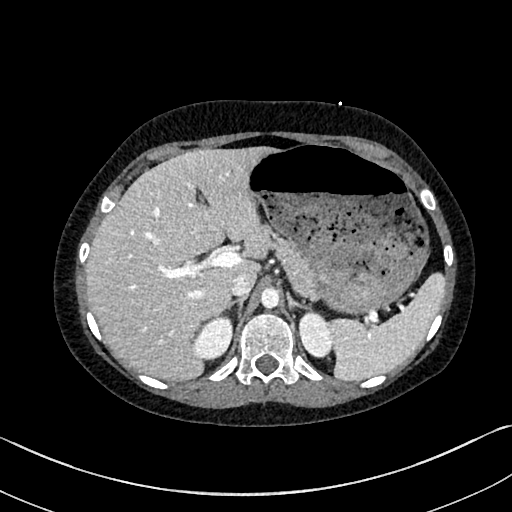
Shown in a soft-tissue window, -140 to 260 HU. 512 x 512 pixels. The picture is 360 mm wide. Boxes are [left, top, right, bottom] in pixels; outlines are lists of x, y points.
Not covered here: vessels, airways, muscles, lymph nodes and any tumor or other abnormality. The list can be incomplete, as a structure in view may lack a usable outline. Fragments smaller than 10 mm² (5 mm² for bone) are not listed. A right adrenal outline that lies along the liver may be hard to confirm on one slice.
Axial CT image, 13-year-old boy, with contrast.
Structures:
Spinal canal at [256, 356, 278, 373]. The liver is at outline 255,147 275,148 252,163 245,180 257,217 269,236 263,265 257,270 236,274 230,282 230,297 225,307 219,314 202,321 193,334 190,351 203,363 201,374 190,380 176,381 134,370 105,339 88,295 87,259 104,218 139,177 177,156 199,150. Spleen: outline 436,272 444,278 443,299 436,316 415,348 384,373 358,380 337,379 334,376 337,356 326,323 332,319 347,318 367,326 379,326 401,312 424,281. The stomach is at outline 310,143 346,148 389,168 404,181 423,218 429,237 425,261 409,287 394,301 377,310 354,314 330,305 322,295 307,258 290,238 271,224 261,200 248,189 249,172 259,159 278,150. Pancreas: outline 278,238 283,238 292,242 309,264 317,284 319,292 318,299 310,300 302,295 299,295 295,291 286,270 274,251 276,240. Right adrenal gland at outline 248,294 247,298 242,301 241,314 239,318 237,317 238,303 236,301 229,308 227,307 227,304 229,301 239,299. Left adrenal gland at [286, 291, 311, 310]. Right kidney: [192, 317, 232, 359]. Left kidney at [299, 312, 331, 357]. Skeleton at [80, 243, 89, 261]; [87, 313, 100, 338]; [102, 197, 114, 211]; [140, 375, 166, 388]; outline 233,358 237,360 237,363 224,378 220,380 210,379 210,377 214,373; outline 262,315 274,316 287,325 292,338 292,359 294,361 299,356 321,377 320,379 310,379 299,371 297,379 291,383 284,381 279,376 265,382 260,377 253,375 249,383 243,383 238,378 236,373 242,357 242,332 250,321 with a hole 264,353 271,354 279,362 278,367 268,376 261,373 255,366 255,360; [362, 376, 384, 387]; [420, 190, 435, 209]; [427, 316, 441, 339]; [444, 246, 452, 264]. Outer skin contour: outline 212,100 309,100 352,106 390,121 422,150 463,214 475,258 475,283 467,325 455,353 438,373 390,401 352,415 300,425 233,427 182,421 145,411 113,394 78,362 62,335 54,306 56,254 74,206 102,166 141,125 175,108.